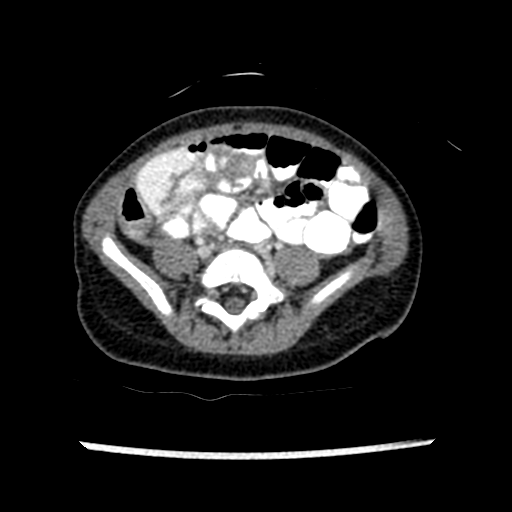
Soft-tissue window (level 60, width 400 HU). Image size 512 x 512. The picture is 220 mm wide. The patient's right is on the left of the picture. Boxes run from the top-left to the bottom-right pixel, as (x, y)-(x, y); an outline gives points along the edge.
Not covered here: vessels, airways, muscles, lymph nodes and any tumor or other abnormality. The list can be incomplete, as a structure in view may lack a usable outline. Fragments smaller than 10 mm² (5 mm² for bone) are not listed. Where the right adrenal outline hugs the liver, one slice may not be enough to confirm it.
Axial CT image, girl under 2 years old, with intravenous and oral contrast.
Structures:
Small intestine: outline (240, 133) (283, 134) (326, 146) (346, 158) (365, 180) (373, 197) (375, 221) (370, 237) (337, 253) (318, 254) (301, 245) (274, 238) (245, 242) (211, 230) (183, 238) (160, 236) (136, 188) (139, 167) (184, 144) (205, 137). Large intestine at (117, 186)-(151, 239). Skeleton: outline (107, 237) (111, 239) (119, 251) (134, 266) (158, 285) (170, 307) (170, 311) (167, 314) (163, 313) (157, 307) (148, 292) (129, 272) (103, 251) (102, 243) (104, 239); outline (229, 250) (242, 250) (252, 254) (260, 263) (263, 269) (262, 273) (283, 294) (281, 300) (270, 303) (254, 318) (247, 317) (235, 330) (217, 316) (204, 311) (202, 303) (196, 304) (199, 299) (205, 299) (205, 303) (215, 302) (229, 314) (239, 315) (258, 297) (257, 291) (244, 281) (227, 281) (211, 287) (203, 283) (202, 277) (210, 264) (220, 254); outline (345, 273) (348, 274) (348, 277) (338, 288) (336, 288) (322, 300) (314, 300) (315, 295) (319, 291). Outer skin contour at outline (212, 106) (281, 106) (316, 116) (368, 148) (401, 183) (419, 220) (423, 253) (411, 306) (404, 319) (389, 334) (320, 371) (267, 381) (220, 381) (154, 371) (118, 361) (94, 344) (82, 325) (76, 303) (72, 226) (78, 203) (98, 174) (145, 132) (185, 112).